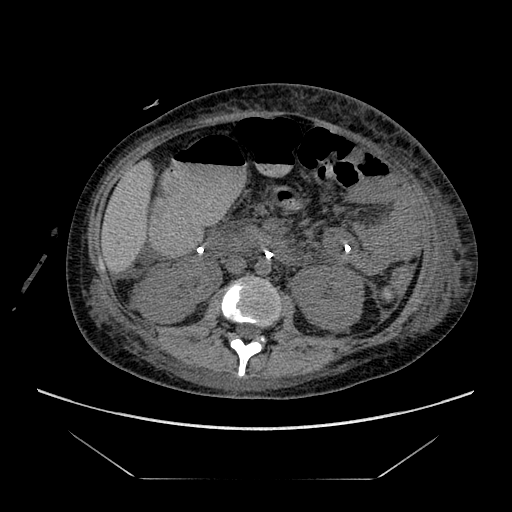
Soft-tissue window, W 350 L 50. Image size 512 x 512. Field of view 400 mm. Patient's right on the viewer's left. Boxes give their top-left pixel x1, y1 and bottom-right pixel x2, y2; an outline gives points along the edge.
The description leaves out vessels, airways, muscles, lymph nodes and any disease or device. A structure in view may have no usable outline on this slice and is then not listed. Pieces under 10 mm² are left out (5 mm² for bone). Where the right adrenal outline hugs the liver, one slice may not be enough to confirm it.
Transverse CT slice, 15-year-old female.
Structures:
| Organ or tissue | Where |
|---|---|
| Liver | outline [144, 161, 149, 161, 152, 168, 145, 240, 133, 260, 120, 272, 113, 273, 106, 267, 103, 256, 104, 219, 122, 177, 136, 164] |
| Stomach | outline [276, 185, 287, 186, 296, 191, 308, 201, 307, 204, 303, 208, 295, 211, 285, 211, 277, 208, 269, 198, 269, 191, 272, 187] |
| Duodenum | outline [238, 224, 263, 228, 303, 244, 311, 250, 312, 257, 301, 265, 285, 265, 255, 255, 232, 253, 211, 256, 197, 251, 196, 247, 214, 229] |
| Small bowel | outline [314, 125, 325, 126, 352, 140, 402, 176, 417, 202, 422, 222, 422, 245, 415, 259, 390, 263, 371, 275, 352, 263, 332, 259, 326, 253, 320, 243, 324, 226, 367, 218, 374, 210, 368, 204, 339, 201, 302, 174, 297, 149, 308, 128] |
| Large bowel | outline [251, 116, 288, 116, 304, 125, 303, 137, 295, 149, 296, 160, 292, 170, 284, 177, 272, 178, 253, 169, 233, 205, 223, 217, 203, 229, 201, 239, 192, 251, 175, 257, 154, 251, 149, 244, 153, 199, 158, 178, 170, 156, 201, 136]; outline [405, 263, 410, 263, 413, 267, 407, 283, 402, 292, 396, 298, 385, 303, 381, 297, 382, 288, 392, 276, 392, 273, 395, 268] |
| Right kidney | outline [187, 257, 202, 257, 217, 263, 222, 275, 220, 285, 210, 297, 197, 304, 189, 315, 179, 321, 163, 324, 147, 319, 132, 302, 133, 286, 152, 268] |
| Left kidney | outline [313, 264, 346, 266, 352, 269, 362, 281, 361, 313, 357, 321, 344, 332, 327, 331, 313, 325, 296, 302, 291, 288, 292, 278, 303, 267] |
| Bone | outline [233, 286, 240, 287, 239, 298, 235, 304, 235, 307, 243, 316, 250, 318, 252, 321, 238, 321, 233, 316, 227, 316, 224, 314, 222, 310, 222, 301, 226, 293]; outline [236, 339, 240, 340, 245, 345, 252, 342, 257, 342, 261, 347, 259, 351, 248, 358, 242, 375, 238, 373, 240, 366, 240, 358, 238, 353, 231, 345, 232, 341] |
| Body surface (skin) | outline [253, 84, 315, 86, 345, 94, 374, 107, 421, 144, 457, 193, 475, 238, 475, 285, 467, 306, 449, 332, 408, 365, 388, 375, 324, 395, 298, 399, 208, 397, 170, 389, 120, 369, 99, 355, 80, 331, 72, 313, 66, 283, 68, 232, 82, 191, 98, 165, 124, 138, 164, 112, 213, 92] |